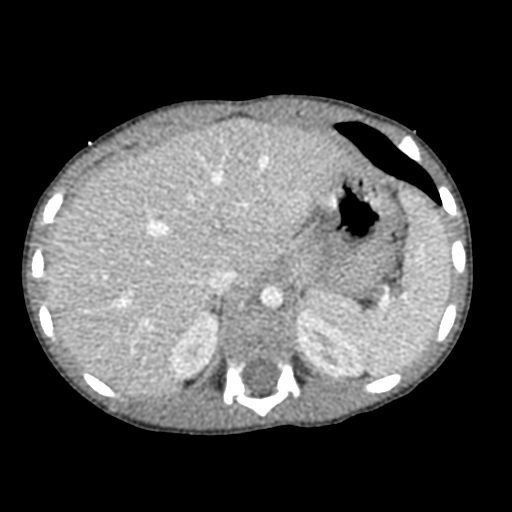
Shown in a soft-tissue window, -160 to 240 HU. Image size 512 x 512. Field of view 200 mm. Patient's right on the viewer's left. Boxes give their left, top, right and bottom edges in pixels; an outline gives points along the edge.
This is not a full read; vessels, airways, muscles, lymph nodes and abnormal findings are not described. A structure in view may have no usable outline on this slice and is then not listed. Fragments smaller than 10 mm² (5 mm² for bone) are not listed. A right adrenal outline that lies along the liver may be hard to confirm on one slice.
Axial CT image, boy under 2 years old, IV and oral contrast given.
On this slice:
Liver: outline (238, 117) (311, 130) (326, 146) (325, 166) (311, 189) (301, 220) (289, 240) (246, 285) (229, 294) (213, 292) (205, 309) (168, 346) (168, 365) (178, 378) (179, 387) (154, 397) (127, 395) (80, 366) (56, 333) (49, 276) (59, 225) (72, 200) (94, 178) (175, 136)
Right kidney: left=169, top=312, right=218, bottom=377
Right adrenal gland: left=210, top=296, right=220, bottom=312
Spinal canal: left=241, top=355, right=279, bottom=393
Pancreas: left=276, top=226, right=327, bottom=286
Left adrenal gland: left=290, top=286, right=301, bottom=316
Left kidney: outline (307, 309) (341, 330) (351, 340) (364, 364) (362, 374) (352, 377) (332, 375) (319, 369) (305, 357) (296, 339) (296, 323) (298, 316)
Spleen: outline (405, 189) (416, 190) (424, 196) (441, 221) (449, 251) (447, 299) (433, 334) (421, 353) (391, 373) (371, 375) (344, 324) (334, 315) (305, 301) (303, 294) (314, 287) (370, 309) (386, 310) (395, 304) (402, 292) (404, 248) (411, 227) (398, 199) (398, 193)
Stomach: outline (345, 171) (356, 172) (384, 185) (392, 194) (406, 225) (393, 279) (384, 291) (371, 296) (354, 297) (324, 285) (329, 245) (323, 232) (310, 220)
Left lung: outline (346, 122) (364, 124) (385, 136) (428, 174) (435, 186) (439, 200) (436, 201) (417, 186) (375, 165) (348, 137) (338, 130) (337, 125)
Bones: left=32, top=250, right=43, bottom=277; left=39, top=306, right=52, bottom=336; left=43, top=198, right=60, bottom=223; left=84, top=373, right=114, bottom=396; outline (280, 364) (282, 366) (288, 365) (291, 368) (293, 379) (299, 391) (296, 396) (291, 391) (288, 391) (287, 395) (264, 415) (260, 415) (250, 407) (240, 403) (237, 400) (236, 395) (232, 397) (231, 403) (228, 404) (224, 401) (227, 373) (232, 365) (234, 368) (241, 367) (238, 375) (244, 386) (244, 395) (249, 398) (262, 399) (272, 396) (278, 391) (277, 384) (282, 373) (282, 368) (279, 365); left=366, top=374, right=400, bottom=392; left=399, top=136, right=419, bottom=160; left=438, top=305, right=455, bottom=340; left=439, top=187, right=456, bottom=215; left=451, top=241, right=465, bottom=271
Skin surface: outline (274, 94) (314, 95) (344, 102) (402, 126) (434, 155) (459, 193) (470, 229) (472, 292) (461, 333) (443, 362) (411, 391) (381, 407) (336, 423) (276, 427) (226, 435) (168, 433) (126, 423) (78, 393) (50, 362) (34, 333) (24, 301) (21, 263) (26, 231) (36, 203) (55, 175) (78, 151) (134, 116) (182, 101) (233, 100)